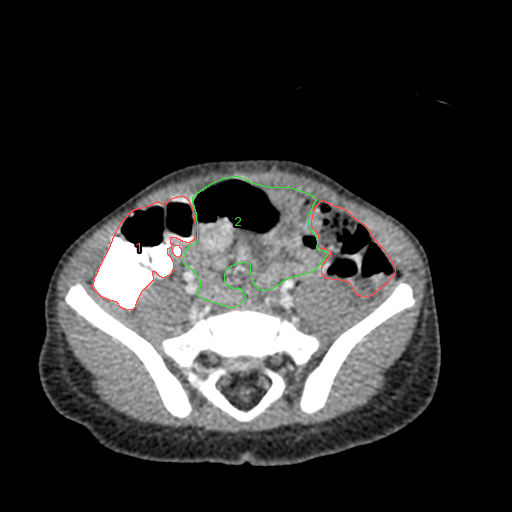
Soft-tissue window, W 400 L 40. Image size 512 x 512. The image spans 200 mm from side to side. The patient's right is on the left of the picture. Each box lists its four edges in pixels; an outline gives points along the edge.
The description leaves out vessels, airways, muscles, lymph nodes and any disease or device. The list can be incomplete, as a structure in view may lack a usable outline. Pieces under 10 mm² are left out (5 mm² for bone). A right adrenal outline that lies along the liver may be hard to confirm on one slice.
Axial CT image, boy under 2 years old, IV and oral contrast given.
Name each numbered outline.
1: large intestine
2: small intestine
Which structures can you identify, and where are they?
Small intestine at outline (232, 176) (263, 186) (294, 188) (315, 197) (308, 223) (316, 236) (317, 248) (328, 253) (311, 272) (290, 277) (266, 290) (254, 285) (248, 263) (230, 266) (225, 271) (224, 280) (231, 287) (240, 288) (245, 297) (239, 305) (228, 307) (196, 294) (200, 280) (182, 259) (188, 246) (197, 240) (192, 197) (209, 184). The large intestine is at outline (177, 196) (186, 197) (191, 204) (195, 236) (190, 242) (170, 238) (173, 245) (181, 248) (179, 257) (170, 247) (167, 249) (173, 261) (171, 273) (161, 277) (153, 271) (153, 280) (141, 292) (133, 309) (122, 308) (115, 301) (100, 296) (92, 286) (94, 277) (122, 220) (136, 208) (157, 201) (165, 204); outline (321, 200) (347, 210) (364, 224) (391, 259) (395, 267) (394, 275) (372, 295) (360, 296) (347, 281) (322, 275) (321, 267) (330, 252) (319, 247) (318, 235) (311, 226) (314, 207). Bones at outline (78, 284) (106, 313) (152, 346) (184, 391) (191, 408) (187, 415) (180, 417) (168, 410) (150, 373) (131, 349) (95, 326) (66, 301) (70, 289); outline (235, 310) (277, 317) (281, 322) (290, 323) (299, 332) (315, 338) (318, 346) (300, 364) (285, 350) (259, 357) (225, 356) (208, 348) (201, 349) (188, 367) (181, 366) (165, 352) (165, 340) (186, 333) (201, 319) (206, 320); outline (220, 369) (224, 372) (217, 378) (214, 384) (215, 388) (234, 408) (245, 413) (253, 409) (271, 387) (272, 379) (267, 371) (277, 374) (282, 379) (284, 388) (281, 394) (257, 415) (247, 421) (239, 420) (215, 405) (189, 379) (189, 374) (191, 373) (198, 380) (203, 382) (213, 372); outline (401, 283) (411, 288) (413, 304) (384, 320) (357, 342) (334, 376) (324, 404) (310, 413) (304, 411) (300, 403) (306, 381) (320, 365) (334, 342) (344, 332) (378, 308). Skin surface: outline (253, 159) (280, 159) (310, 166) (392, 216) (417, 239) (431, 273) (440, 334) (440, 370) (433, 397) (413, 421) (384, 438) (289, 465) (160, 462) (113, 451) (59, 412) (42, 386) (39, 354) (45, 301) (52, 274) (62, 255) (80, 235) (163, 176) (196, 164).